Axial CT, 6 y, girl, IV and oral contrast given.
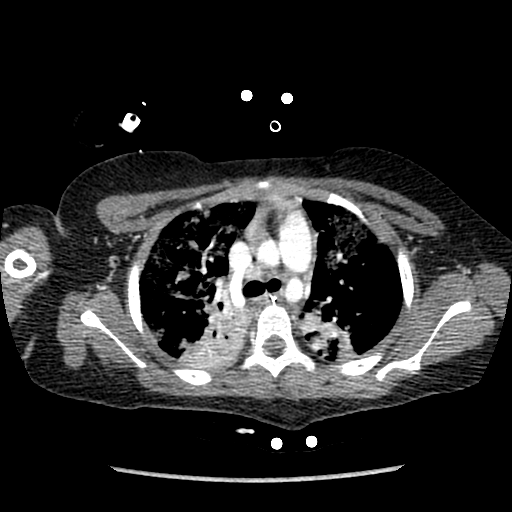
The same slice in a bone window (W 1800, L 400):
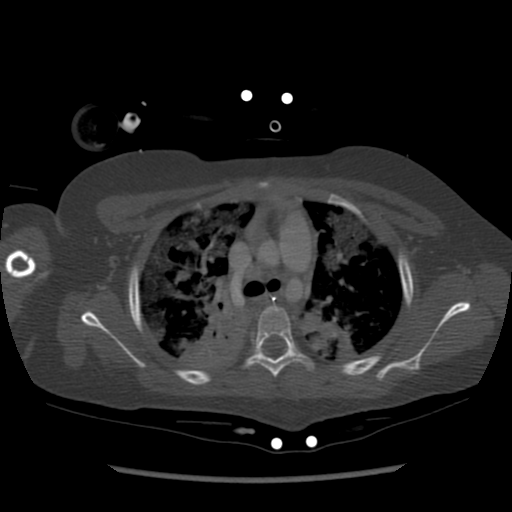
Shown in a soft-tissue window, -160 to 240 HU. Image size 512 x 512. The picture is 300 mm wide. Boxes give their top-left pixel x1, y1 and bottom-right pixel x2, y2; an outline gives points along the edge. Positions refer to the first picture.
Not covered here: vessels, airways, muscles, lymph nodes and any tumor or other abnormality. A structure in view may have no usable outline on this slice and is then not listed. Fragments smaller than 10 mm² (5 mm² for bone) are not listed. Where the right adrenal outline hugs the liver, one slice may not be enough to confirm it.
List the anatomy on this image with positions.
| Structure | Location |
|---|---|
| Right lung | outline [239, 202, 251, 202, 255, 210, 228, 249, 227, 273, 214, 280, 215, 290, 204, 303, 207, 324, 199, 338, 184, 341, 179, 354, 172, 356, 160, 347, 158, 333, 146, 322, 141, 311, 140, 278, 144, 268, 155, 256, 162, 230, 175, 217, 188, 211, 205, 213, 218, 204]; 33.8 cm² |
| Esophagus | x1=261 y1=293 x2=282 y2=306 |
| Spinal canal | outline [272, 336, 279, 337, 283, 340, 286, 345, 286, 349, 283, 353, 277, 356, 268, 355, 264, 350, 265, 341] |
| Thymus | x1=264 y1=200 x2=294 y2=209 |
| Left lung | outline [307, 200, 342, 207, 390, 249, 397, 264, 403, 298, 400, 312, 389, 332, 362, 353, 355, 351, 348, 331, 335, 319, 324, 320, 317, 307, 307, 309, 305, 306, 311, 291, 318, 236, 304, 208]; 33.6 cm² |
| Bones | outline [17, 249, 20, 249, 29, 255, 36, 265, 35, 269, 30, 275, 21, 278, 11, 276, 4, 268, 6, 257, 11, 252]; outline [88, 310, 92, 312, 99, 319, 100, 322, 135, 357, 144, 363, 144, 367, 139, 366, 109, 334, 98, 327, 86, 325, 81, 320, 80, 318, 82, 314]; outline [136, 266, 140, 268, 137, 274, 139, 313, 141, 321, 140, 330, 136, 327, 132, 319, 128, 301, 128, 287, 130, 275, 132, 270]; outline [190, 369, 201, 370, 208, 376, 209, 380, 206, 383, 195, 385, 184, 380, 177, 374, 178, 370]; outline [272, 307, 280, 308, 285, 313, 295, 347, 313, 363, 313, 369, 307, 369, 300, 362, 291, 362, 285, 365, 276, 375, 273, 375, 268, 369, 258, 363, 248, 367, 245, 366, 246, 360, 254, 352, 259, 317, 267, 308] with a hole [273, 333, 282, 337, 287, 346, 285, 352, 275, 359, 266, 356, 262, 352, 261, 347, 264, 340]; outline [331, 194, 339, 196, 354, 205, 360, 211, 361, 216, 343, 205, 329, 202, 328, 198]; outline [370, 356, 378, 356, 379, 358, 369, 369, 363, 373, 352, 376, 346, 374, 343, 371, 344, 366, 347, 363, 353, 360, 367, 358]; outline [461, 301, 469, 302, 470, 308, 467, 311, 453, 315, 441, 325, 423, 351, 420, 357, 419, 367, 417, 369, 410, 370, 394, 367, 390, 369, 381, 379, 378, 379, 376, 377, 378, 371, 388, 364, 392, 362, 406, 360, 414, 356, 431, 338, 434, 330, 448, 309, 455, 303]; outline [400, 254, 403, 254, 407, 259, 413, 281, 413, 295, 409, 305, 404, 296, 402, 280, 398, 265, 398, 257] |
| Skin surface | outline [348, 147, 387, 150, 415, 162, 510, 237, 510, 299, 489, 359, 471, 385, 401, 405, 332, 417, 306, 430, 280, 431, 258, 421, 225, 413, 153, 407, 120, 409, 79, 401, 52, 393, 32, 378, 19, 352, 1, 299, 1, 216, 9, 208, 19, 204, 52, 206, 84, 170, 97, 162, 129, 152, 175, 150, 204, 160, 225, 161, 317, 156] |